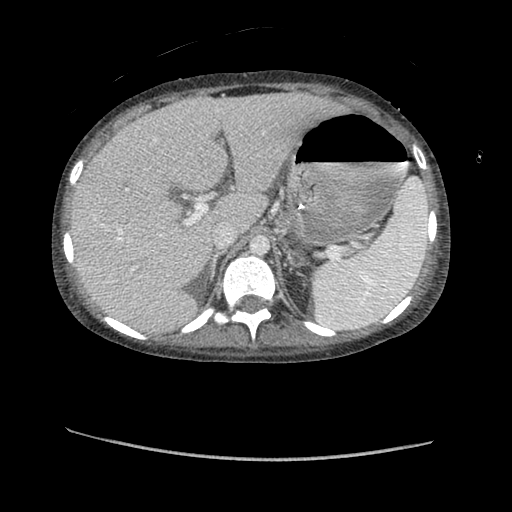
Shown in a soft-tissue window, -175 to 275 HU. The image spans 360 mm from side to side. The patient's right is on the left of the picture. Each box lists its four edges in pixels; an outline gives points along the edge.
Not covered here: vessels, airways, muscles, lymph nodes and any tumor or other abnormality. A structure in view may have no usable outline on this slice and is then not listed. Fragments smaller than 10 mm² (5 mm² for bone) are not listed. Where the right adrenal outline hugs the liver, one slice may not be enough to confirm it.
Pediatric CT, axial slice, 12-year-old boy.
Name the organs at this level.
Spinal canal, liver, spleen, stomach, right adrenal gland and left adrenal gland.
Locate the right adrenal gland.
Outline (215, 251) (218, 253) (218, 260) (213, 281) (212, 283) (210, 283) (207, 281) (205, 275) (208, 265).
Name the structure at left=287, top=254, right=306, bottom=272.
Left adrenal gland.
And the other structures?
- Spinal canal: outline (245, 295) (252, 295) (258, 298) (259, 306) (256, 311) (245, 311) (239, 306) (239, 299)
- Liver: outline (290, 91) (325, 96) (351, 106) (353, 110) (322, 117) (302, 131) (266, 190) (269, 203) (264, 212) (229, 247) (215, 248) (200, 273) (183, 288) (199, 304) (196, 315) (173, 331) (152, 334) (126, 325) (106, 313) (84, 286) (73, 249) (74, 195) (94, 155) (134, 120) (179, 100) (200, 95) (225, 97)
- Spleen: outline (412, 175) (422, 181) (427, 210) (424, 254) (413, 283) (385, 314) (366, 325) (345, 330) (322, 325) (314, 312) (314, 273) (328, 262) (351, 256) (369, 246) (385, 228) (404, 181)
- Stomach: outline (353, 112) (372, 118) (404, 143) (409, 154) (408, 169) (390, 206) (370, 228) (344, 241) (310, 245) (298, 233) (288, 207) (290, 160) (297, 144) (314, 124)
- Bones: outline (67, 233) (69, 234) (72, 242) (73, 259) (71, 261) (68, 260) (64, 251) (63, 242) (64, 236); left=70, top=161, right=82, bottom=183; outline (107, 317) (110, 317) (128, 326) (141, 334) (144, 338) (140, 339) (133, 337) (115, 329) (105, 320) (105, 318); outline (208, 309) (212, 310) (213, 312) (201, 326) (189, 332) (182, 331) (182, 329) (187, 324); left=214, top=313, right=227, bottom=323; outline (240, 257) (251, 260) (262, 260) (268, 266) (274, 281) (274, 291) (270, 298) (263, 298) (253, 293) (246, 293) (232, 304) (226, 299) (223, 288) (226, 270) (233, 261); outline (264, 308) (269, 312) (270, 316) (259, 322) (255, 329) (255, 336) (253, 338) (249, 327) (244, 322) (234, 321) (232, 319) (232, 316) (237, 311) (252, 314); outline (306, 322) (321, 325) (333, 330) (334, 333) (331, 336) (322, 336) (310, 330) (306, 326); outline (409, 296) (410, 300) (406, 307) (393, 319) (384, 322) (383, 320) (386, 316) (402, 300); left=413, top=146, right=426, bottom=168; outline (431, 212) (434, 213) (436, 219) (436, 232) (433, 240) (431, 241) (427, 235) (428, 218)
- Skin surface: outline (261, 70) (311, 72) (350, 80) (386, 100) (415, 127) (437, 162) (449, 212) (449, 264) (436, 303) (416, 326) (391, 339) (349, 355) (295, 363) (230, 363) (160, 357) (125, 347) (94, 333) (65, 304) (52, 265) (54, 204) (62, 173) (73, 151) (110, 110) (149, 88) (203, 74)